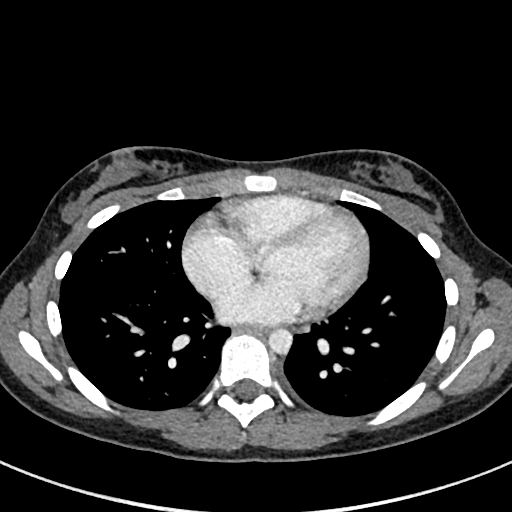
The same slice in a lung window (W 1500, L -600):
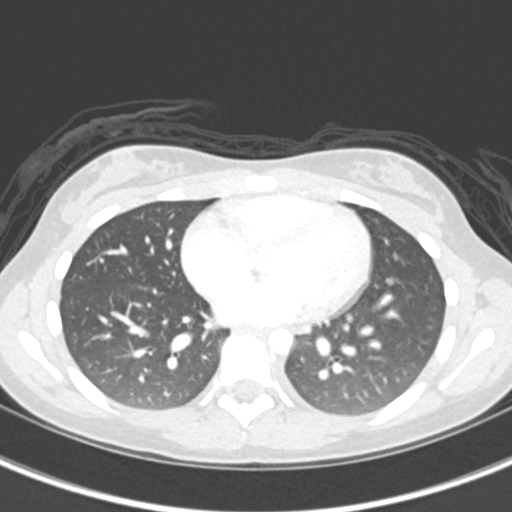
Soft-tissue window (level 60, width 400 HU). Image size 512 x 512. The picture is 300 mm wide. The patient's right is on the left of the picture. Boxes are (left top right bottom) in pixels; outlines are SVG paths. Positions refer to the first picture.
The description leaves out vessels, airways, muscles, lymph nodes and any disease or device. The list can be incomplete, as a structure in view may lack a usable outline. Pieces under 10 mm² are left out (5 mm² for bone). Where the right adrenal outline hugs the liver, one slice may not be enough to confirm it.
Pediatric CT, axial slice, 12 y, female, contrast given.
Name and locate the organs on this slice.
[{"structure": "vertebral canal", "location": ["outline M242 380H249L255 383L260 389L259 393L255 397L249 399H241L233 395L231 391L232 387L237 382Z"]},
{"structure": "right lung", "location": ["outline M207 198L215 201L186 229L180 257L188 281L211 308L212 314L203 324L205 329H229L220 347L217 369L197 396L178 407L144 409L115 401L80 370L64 340L60 289L72 257L95 229L122 212L160 200Z with a hole M131 324L140 327L144 334L132 333Z with a hole M181 333L189 334L190 342L173 353L171 342Z with a hole M172 355L177 361L173 369L167 366Z"], "area": "area 84.4 cm²"},
{"structure": "left lung", "location": ["outline M348 203L376 210L412 235L432 258L443 282L445 297L443 325L437 344L414 381L387 404L373 411L351 415L329 413L309 404L295 390L284 371L295 336L308 334L315 325L327 324L356 297L368 279L370 236L354 211L346 205Z with a hole M318 337H324L330 343V352L326 356H322L315 346Z with a hole M344 345L353 347L355 353L345 354L341 350Z with a hole M335 361L344 368L338 374L331 369Z with a hole M322 369L328 370L325 379L318 375Z"], "area": "area 62.7 cm²"},
{"structure": "heart", "location": ["outline M260 193L298 195L346 208L352 211L367 234L369 256L365 278L359 288L328 315L292 326L221 322L211 303L186 274L182 264V245L192 223L226 198Z"], "area": "area 69.5 cm²"},
{"structure": "esophagus", "location": ["outline M239 326H254L268 330L269 335L267 341L264 343L256 336L248 333L235 334L233 332V329Z"], "area": "area 1.2 cm²"},
{"structure": "right breast", "location": ["outline M131 147L142 148L150 158L183 162L188 166L190 174L152 185L124 187L106 192L89 203L71 225L63 223L59 217L58 208L71 192L89 181V170L92 164L110 152Z"], "area": "area 13.6 cm²"},
{"structure": "left breast", "location": ["outline M353 160L395 161L407 166L441 200L444 209V222L440 223L437 220L433 206L421 197L368 185L352 178L348 174L346 166Z"], "area": "area 8.0 cm²"},
{"structure": "bone", "location": ["outline M22 331L28 333L37 341L43 356L61 374V379H56L40 362L32 357L25 350L19 338V333Z", "outline M51 301L57 306L61 324L60 331L55 335L50 331L46 315L47 305Z", "outline M66 251H68L71 254V259L63 276L57 278L55 275L56 264L62 254Z", "outline M69 368L77 370L102 394L109 409H104L95 404L77 388L70 377L68 372Z", "outline M114 205L118 206L119 208L112 216L93 228L88 227V222L95 214L105 208Z", "(158 188 183 199)", "(202 392 212 403)", "outline M224 394L229 396L237 404H251L260 395L266 394L273 401V405L270 408L263 410L252 418L244 427L232 413L218 404V400Z", "outline M242 335L251 336L263 344L269 359L268 372L270 379L273 383L275 382L284 393L290 401V405L282 399L279 391L272 383L271 385L264 386L249 377L238 379L230 385H224L222 383L220 375L222 372L224 346L227 341L234 336Z", "outline M247 176H270L276 181L275 187L271 190H249L244 183Z", "outline M343 190L363 196L376 203L380 208L378 209L354 201L341 199L340 196Z", "outline M422 382L425 384L422 392L409 407L396 416L384 422L378 424L370 423L389 404L411 388Z", "outline M420 233L426 234L435 242L440 252L438 257L432 256L424 248L418 239V235Z", "outline M450 326H452L455 331L454 342L449 355L444 361L441 362L436 356V350L443 333Z", "outline M485 329H490L494 334V339L491 344L479 351L465 364L455 377L444 388H441L440 384L466 359L474 340Z", "outline M448 279L453 280L458 289V299L454 304H449L446 299L445 282Z"]},
{"structure": "body surface (skin)", "location": ["outline M130 146L184 148L235 160H278L331 150L374 149L392 152L417 163L448 190L476 236L510 260V391L470 419L417 441L360 455L279 463L192 461L137 451L73 433L36 415L0 385L1 268L23 247L50 200L68 179L100 156Z"]}]